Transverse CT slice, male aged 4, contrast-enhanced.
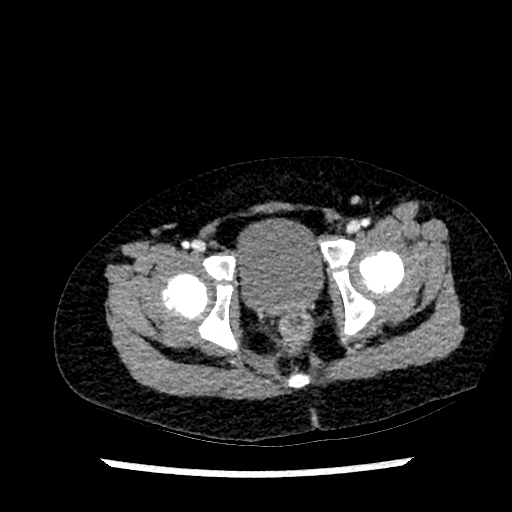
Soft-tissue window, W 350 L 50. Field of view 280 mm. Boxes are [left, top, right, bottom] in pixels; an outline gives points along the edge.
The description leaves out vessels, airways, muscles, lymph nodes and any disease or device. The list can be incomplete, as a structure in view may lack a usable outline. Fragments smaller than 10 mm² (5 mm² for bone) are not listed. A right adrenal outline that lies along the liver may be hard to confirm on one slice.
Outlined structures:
- Right femoral head: [164, 273, 207, 318]
- Urinary bladder: outline 268,219 286,219 304,225 313,236 322,266 319,293 306,303 277,311 251,307 242,295 240,283 239,235 248,225
- Rectum: [277, 310, 314, 359]
- Left femoral head: [359, 249, 404, 295]
- Other bones: outline 218,285 230,285 232,287 232,292 229,300 228,319 229,327 236,344 236,348 233,350 225,348 208,339 203,338 199,331 199,327 215,305 217,298 216,288; [203, 256, 235, 280]; [289, 375, 308, 387]; [321, 239, 354, 268]; outline 344,269 346,269 348,272 349,281 352,287 375,306 374,314 361,328 353,334 347,334 344,331 345,308 341,292 333,276 334,272 340,272
- Skin surface: outline 284,156 334,156 379,166 452,198 483,224 510,264 510,298 492,351 477,381 462,393 377,423 263,441 227,441 170,431 107,411 76,394 66,383 56,361 54,321 62,291 81,258 127,214 160,192 223,166